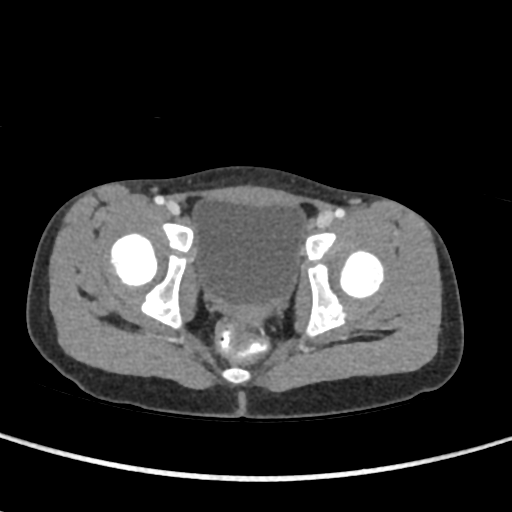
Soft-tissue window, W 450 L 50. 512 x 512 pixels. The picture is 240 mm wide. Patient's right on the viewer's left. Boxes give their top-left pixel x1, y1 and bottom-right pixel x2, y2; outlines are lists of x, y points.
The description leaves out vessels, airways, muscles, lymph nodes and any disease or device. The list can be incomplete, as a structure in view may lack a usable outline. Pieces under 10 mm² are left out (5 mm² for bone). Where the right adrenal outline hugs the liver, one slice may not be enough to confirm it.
Transverse CT slice, 4 y, girl, with contrast.
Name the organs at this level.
Right proximal femur, urinary bladder, rectum, uterus and cervix and left proximal femur.
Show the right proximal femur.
At x1=111 y1=234 x2=156 y2=283.
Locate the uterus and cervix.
At x1=235 y1=308 x2=272 y2=322.
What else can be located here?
Urinary bladder: outline [203, 199, 293, 204, 301, 210, 304, 232, 296, 270, 291, 288, 281, 301, 244, 308, 228, 305, 207, 293, 198, 274, 193, 218, 194, 206]
Rectum: x1=214 y1=323 x2=270 y2=365
Left proximal femur: x1=340 y1=251 x2=383 y2=297
Other bones: outline [171, 255, 185, 259, 185, 267, 181, 275, 178, 288, 178, 307, 181, 321, 178, 327, 166, 324, 146, 314, 141, 309, 141, 306, 146, 299, 146, 295, 165, 279]; x1=163 y1=223 x2=193 y2=251; x1=220 y1=331 x2=229 y2=349; x1=223 y1=368 x2=248 y2=382; x1=239 y1=342 x2=266 y2=355; x1=306 y1=233 x2=335 y2=260; x1=307 y1=264 x2=345 y2=335
Skin surface: outline [225, 166, 273, 168, 337, 188, 382, 196, 425, 219, 437, 232, 449, 254, 461, 303, 463, 348, 450, 378, 431, 391, 387, 409, 328, 419, 258, 422, 188, 419, 111, 405, 91, 397, 58, 372, 35, 346, 26, 319, 34, 256, 55, 213, 78, 194, 109, 182, 169, 178]